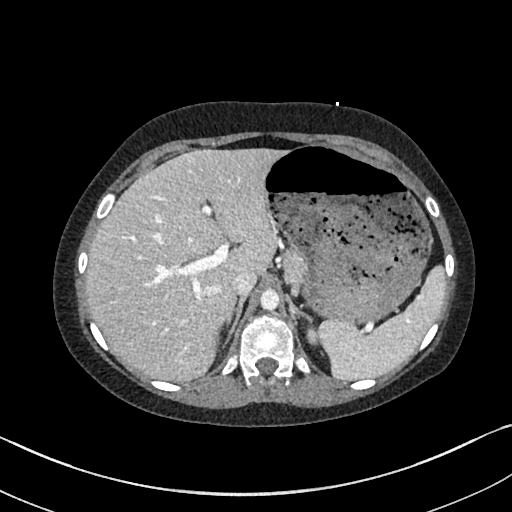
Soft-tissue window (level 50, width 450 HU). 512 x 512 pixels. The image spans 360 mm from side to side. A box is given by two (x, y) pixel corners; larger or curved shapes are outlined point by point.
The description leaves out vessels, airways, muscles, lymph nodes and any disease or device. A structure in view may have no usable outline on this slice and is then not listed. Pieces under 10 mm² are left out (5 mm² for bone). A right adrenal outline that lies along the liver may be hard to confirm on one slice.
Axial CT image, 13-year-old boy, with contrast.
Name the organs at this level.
Liver, right adrenal, vertebral canal, stomach, pancreas, left adrenal, left kidney and spleen.
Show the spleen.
Outline (437, 265) (442, 267) (446, 276) (443, 300) (433, 323) (412, 353) (393, 369) (377, 377) (336, 378) (331, 372) (330, 357) (320, 339) (320, 325) (328, 319) (340, 320) (367, 334) (402, 313) (417, 298) (429, 273); area 30.9 cm².
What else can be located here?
- Liver: outline (206, 149) (287, 150) (263, 170) (261, 178) (263, 206) (275, 233) (275, 249) (263, 272) (242, 271) (232, 278) (230, 285) (236, 303) (225, 313) (208, 368) (191, 379) (157, 379) (118, 355) (96, 324) (88, 298) (90, 252) (105, 218) (132, 184) (177, 156); area 154.0 cm²
- Right adrenal: outline (241, 295) (244, 296) (245, 299) (242, 303) (238, 320) (230, 337) (222, 348) (236, 318) (236, 314) (234, 313) (227, 325) (227, 314) (230, 310) (237, 306); area 1.7 cm²
- Vertebral canal: (256, 357)-(277, 375)
- Stomach: outline (303, 145) (327, 146) (395, 174) (408, 187) (429, 225) (432, 246) (415, 287) (394, 310) (373, 322) (359, 325) (346, 319) (323, 316) (311, 309) (301, 293) (305, 280) (304, 258) (267, 211) (264, 196) (266, 169) (282, 155); area 104.7 cm²
- Pancreas: (282, 247)-(303, 297); area 4.0 cm²
- Left adrenal: outline (286, 293) (289, 295) (293, 304) (300, 311) (311, 317) (311, 322) (301, 316) (298, 316) (296, 319) (292, 318) (289, 312) (289, 303) (286, 301) (285, 298); area 1.3 cm²
- Left kidney: (306, 327)-(318, 344)
- Bone: (78, 253)-(87, 272); (90, 324)-(107, 349); (97, 194)-(113, 217); (152, 381)-(179, 391); (223, 356)-(237, 374); (240, 316)-(293, 384); (296, 358)-(309, 372); (352, 379)-(374, 389); (420, 324)-(437, 348); (426, 198)-(438, 216); (445, 255)-(453, 275)
- Body surface (skin): outline (222, 101) (315, 102) (357, 108) (390, 122) (423, 152) (459, 207) (471, 238) (475, 260) (475, 287) (467, 327) (454, 356) (439, 373) (390, 401) (352, 415) (281, 427) (231, 427) (180, 421) (135, 407) (104, 388) (74, 358) (58, 327) (52, 282) (60, 239) (80, 197) (120, 145) (141, 126) (178, 108)